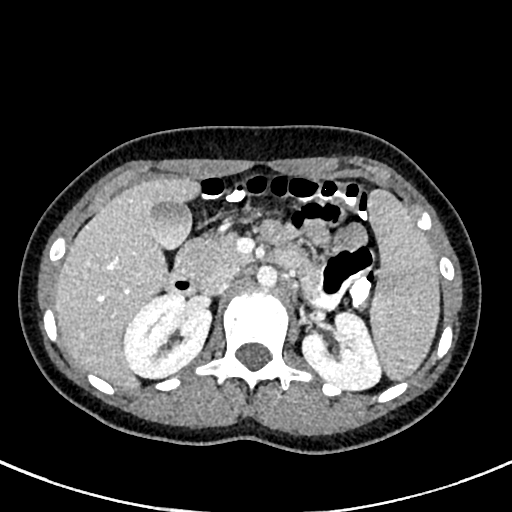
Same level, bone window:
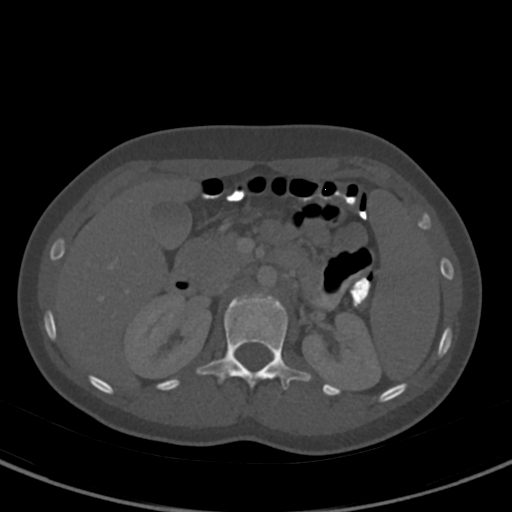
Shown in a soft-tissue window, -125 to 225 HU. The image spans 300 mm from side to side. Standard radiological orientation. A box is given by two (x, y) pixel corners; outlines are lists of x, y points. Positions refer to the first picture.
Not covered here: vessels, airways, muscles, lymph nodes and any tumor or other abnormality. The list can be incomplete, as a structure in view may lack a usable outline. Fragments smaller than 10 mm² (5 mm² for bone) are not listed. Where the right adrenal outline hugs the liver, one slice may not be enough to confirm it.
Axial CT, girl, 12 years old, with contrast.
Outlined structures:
Liver: outline (161, 179) (194, 181) (200, 185) (200, 190) (186, 201) (174, 197) (158, 199) (146, 210) (145, 225) (163, 254) (167, 277) (164, 287) (133, 312) (121, 333) (123, 362) (140, 386) (140, 395) (133, 399) (107, 380) (80, 370) (71, 360) (58, 327) (55, 294) (66, 254) (80, 231) (126, 188). Right kidney: outline (167, 293) (179, 294) (188, 302) (208, 309) (211, 321) (201, 349) (187, 364) (165, 377) (143, 377) (130, 369) (124, 357) (124, 333) (132, 318) (148, 301). The gallbladder is at (146, 198)-(191, 249). Duodenum at (165, 237)-(206, 297); (265, 244)-(306, 269). Large intestine: outline (258, 173) (359, 182) (367, 188) (367, 220) (358, 218) (341, 204) (325, 199) (300, 201) (248, 195) (241, 201) (233, 203) (224, 199) (204, 200) (200, 197) (202, 187) (199, 180) (203, 178) (221, 176) (228, 182) (234, 182); (348, 269)-(375, 313). The pancreas is at outline (229, 233) (233, 233) (237, 236) (237, 251) (240, 254) (251, 254) (252, 261) (248, 264) (219, 265) (203, 272) (201, 270) (201, 265) (209, 242) (217, 236). The spinal canal is at (235, 343)-(272, 371). Small intestine at outline (313, 201) (337, 204) (352, 220) (362, 223) (375, 255) (373, 265) (346, 287) (331, 312) (311, 308) (304, 301) (298, 284) (299, 272) (310, 257) (318, 254) (318, 248) (304, 238) (267, 245) (257, 236) (262, 220) (272, 218) (282, 222) (289, 208). Left kidney at outline (341, 312) (349, 312) (360, 318) (371, 340) (380, 366) (380, 376) (378, 381) (370, 387) (345, 389) (333, 385) (317, 373) (303, 355) (304, 338) (310, 333) (317, 332) (327, 341) (331, 355) (334, 358) (340, 357) (340, 340) (335, 319). The spleen is at outline (376, 189) (393, 194) (409, 213) (429, 245) (439, 280) (438, 318) (431, 344) (416, 370) (397, 381) (387, 376) (372, 336) (370, 306) (380, 268) (380, 254) (369, 219) (368, 198). Bones: (44, 310)-(56, 339); (50, 238)-(64, 260); (88, 375)-(113, 394); (156, 378)-(179, 390); outline (254, 292) (271, 295) (284, 307) (287, 326) (281, 347) (282, 359) (288, 367) (308, 373) (311, 376) (309, 380) (292, 379) (284, 389) (280, 377) (276, 376) (271, 379) (257, 379) (250, 387) (248, 382) (239, 376) (227, 376) (219, 382) (219, 378) (213, 373) (202, 375) (196, 372) (197, 368) (225, 356) (225, 311) (236, 296) (250, 296) with a hole (249, 341) (262, 343) (273, 355) (272, 360) (256, 372) (251, 372) (234, 356) (235, 350); (322, 383)-(340, 395); (379, 383)-(406, 401); (418, 213)-(430, 229); (437, 327)-(451, 356); (440, 258)-(453, 279). Skin surface at outline (292, 124) (352, 128) (389, 142) (425, 173) (460, 217) (479, 267) (481, 306) (473, 347) (449, 392) (420, 420) (395, 435) (357, 449) (316, 455) (248, 440) (183, 445) (147, 439) (114, 429) (71, 403) (47, 380) (34, 361) (22, 332) (18, 311) (22, 259) (30, 236) (45, 210) (98, 158) (139, 136) (192, 126).